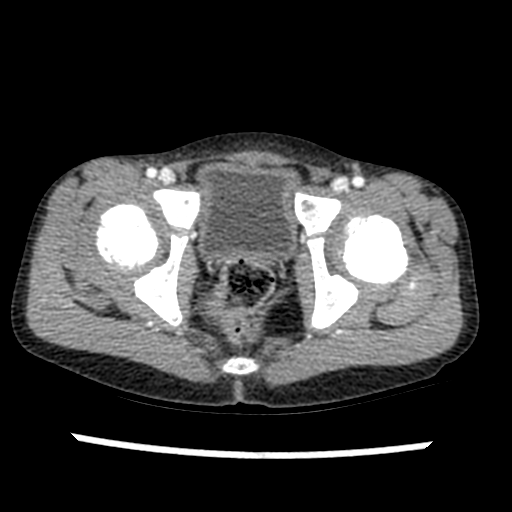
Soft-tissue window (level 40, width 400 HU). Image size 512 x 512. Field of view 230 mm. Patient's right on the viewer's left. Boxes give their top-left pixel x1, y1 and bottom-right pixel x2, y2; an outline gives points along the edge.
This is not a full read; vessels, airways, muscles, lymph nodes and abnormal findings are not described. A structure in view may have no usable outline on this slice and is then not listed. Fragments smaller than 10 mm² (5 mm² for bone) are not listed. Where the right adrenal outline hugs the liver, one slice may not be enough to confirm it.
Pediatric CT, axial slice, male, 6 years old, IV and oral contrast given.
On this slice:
| Label | Position |
|---|---|
| Right femoral head | outline [119, 205, 133, 205, 140, 208, 155, 232, 155, 249, 150, 257, 138, 267, 121, 268, 114, 265, 104, 256, 98, 244, 97, 228, 100, 219, 108, 210] |
| Urinary bladder | outline [214, 164, 293, 173, 295, 179, 289, 206, 296, 242, 290, 255, 273, 259, 244, 256, 210, 259, 202, 256, 199, 239, 204, 196, 200, 173, 206, 166] |
| Rectum | outline [233, 257, 259, 262, 267, 266, 275, 278, 273, 291, 258, 311, 262, 325, 261, 335, 257, 341, 246, 347, 230, 344, 206, 317, 201, 307, 202, 298, 217, 282, 220, 267, 227, 259] |
| Left proximal femur | outline [369, 215, 388, 218, 397, 226, 401, 235, 407, 257, 405, 269, 400, 276, 388, 283, 375, 283, 360, 279, 348, 270, 344, 261, 347, 225, 356, 218] |
| Other bones | outline [172, 234, 180, 238, 187, 236, 176, 280, 176, 297, 182, 317, 177, 325, 172, 325, 156, 313, 136, 295, 134, 289, 134, 282, 137, 279, 167, 261, 170, 255]; x1=153 y1=190 x2=199 y2=229; x1=224 y1=358 x2=256 y2=373; x1=295 y1=192 x2=340 y2=235; outline [320, 237, 324, 240, 323, 255, 327, 272, 331, 276, 337, 274, 353, 284, 358, 294, 355, 302, 334, 322, 326, 327, 316, 328, 312, 325, 311, 319, 315, 304, 315, 282, 311, 253, 307, 242, 310, 239] |
| Outer skin contour | outline [233, 132, 270, 132, 302, 138, 352, 158, 417, 174, 443, 189, 460, 209, 471, 245, 478, 324, 467, 349, 442, 370, 417, 383, 346, 401, 294, 408, 210, 407, 159, 401, 97, 383, 29, 352, 14, 332, 12, 295, 32, 218, 51, 185, 70, 169, 95, 158, 158, 152] |